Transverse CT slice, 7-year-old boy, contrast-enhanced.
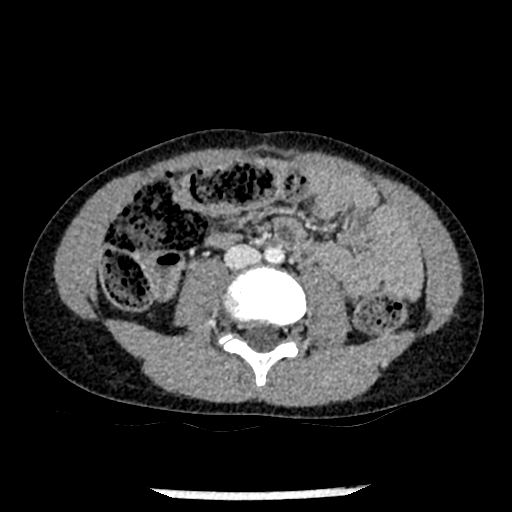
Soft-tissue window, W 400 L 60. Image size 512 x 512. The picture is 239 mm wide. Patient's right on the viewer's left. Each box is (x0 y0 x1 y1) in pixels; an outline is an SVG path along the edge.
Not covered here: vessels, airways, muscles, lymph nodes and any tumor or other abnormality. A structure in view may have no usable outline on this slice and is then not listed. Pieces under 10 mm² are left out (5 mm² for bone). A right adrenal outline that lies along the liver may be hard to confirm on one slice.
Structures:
Large intestine: outline M180 168L186 169L171 188L173 201L181 208L201 212L207 218V236L202 243L186 250L161 249L149 254L139 253L137 255L155 286L156 297L149 307L129 311L113 301L102 286L98 264L102 240L117 212L138 188L162 173Z; outline M235 161H254L272 168H298L307 177L310 192L297 202L276 200L250 209L233 205L203 204L190 197L188 187L192 172L201 166Z; outline M375 291H388L398 294L403 299L406 309V315L403 322L395 330L380 336L370 335L359 331L354 327L352 322L354 311L359 302L368 294Z. The small intestine is at outline M164 251L182 252L183 261L176 292L167 301L159 302L158 288L148 266L141 256L147 257Z; outline M186 175V194L192 201L203 206L234 207L238 209L239 212L211 213L191 207H183L179 201H176L174 199L173 190L179 181Z; outline M214 232L240 234L242 235V238L240 241L230 245L225 250L218 246H207L205 244L210 235Z; outline M259 157L330 166L366 179L409 223L417 236L424 269L421 296L411 302L397 291L376 288L350 299L336 277L321 263L302 268L284 245L274 241L273 219L290 216L310 237L329 241L350 228L353 216L348 210L340 209L331 218L315 219L307 206L313 187L306 172L298 166L268 165Z. Bones at outline M227 335L244 342L251 349L258 353L269 352L279 345L287 342L293 343L297 349V352L291 357H282L274 362L267 371L264 383L259 385L256 382L253 368L239 354L227 351L224 348L221 343V339Z; outline M261 267L283 272L299 285L305 298V311L297 320L277 324L263 319H240L233 314L228 304L230 286L238 278Z. Skin surface at outline M216 128L293 130L329 136L397 166L443 201L471 242L483 285V319L479 338L468 361L452 380L409 405L354 417L296 419L200 415L141 407L96 395L65 378L45 360L26 326L23 285L33 248L50 219L78 188L120 160L166 140Z.